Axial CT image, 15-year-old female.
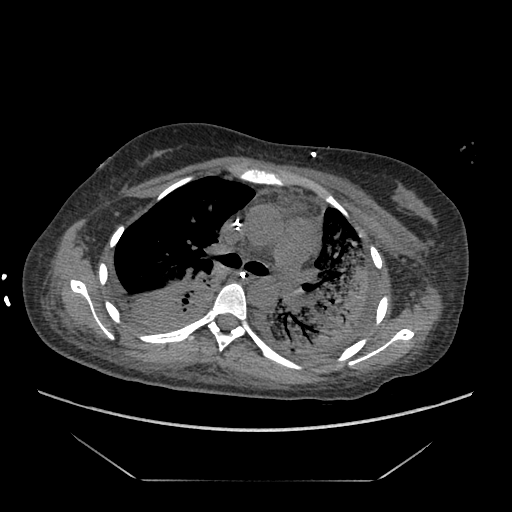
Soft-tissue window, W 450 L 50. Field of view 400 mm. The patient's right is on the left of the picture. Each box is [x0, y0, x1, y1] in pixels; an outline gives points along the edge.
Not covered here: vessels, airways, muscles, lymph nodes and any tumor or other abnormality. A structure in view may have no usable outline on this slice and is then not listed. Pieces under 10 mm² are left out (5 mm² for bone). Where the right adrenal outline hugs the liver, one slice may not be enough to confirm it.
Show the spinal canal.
At [217, 313, 236, 330].
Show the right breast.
Outline 176,124 202,124 232,130 244,135 247,151 243,155 196,161 129,187 120,187 112,182 107,173 107,164 119,149 144,133; 32.3 cm².
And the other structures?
- Right lung: outline 206,176 245,184 255,193 225,220 216,241 204,249 212,259 209,272 201,269 194,272 189,267 181,277 170,279 161,287 134,293 127,291 114,266 114,251 124,231 171,192; 56.6 cm²
- Esophagus: [228, 269, 254, 285]; 2.0 cm²
- Left lung: outline 328,207 337,209 351,223 361,239 361,247 352,258 347,275 339,282 308,291 304,288 304,285 313,282 316,277 313,260 319,248 322,217; 16.6 cm²
- Left breast: outline 349,152 384,156 421,172 456,209 463,227 460,240 445,250 424,243 342,172 342,159; 37.0 cm²
- Bones: outline 72,280 78,280 84,284 89,299 92,303 93,310 100,319 102,326 111,334 111,338 104,332 93,316 89,308 87,299 83,295 72,289 70,285 70,282; [99, 264, 107, 283]; [106, 303, 119, 321]; [110, 228, 123, 245]; outline 230,284 237,284 243,291 245,316 241,319 230,312 217,314 213,318 213,321 219,329 218,333 223,336 229,336 235,328 246,325 270,349 297,367 288,367 267,357 247,331 235,337 221,349 216,336 206,323 197,327 180,341 153,343 142,339 143,336 179,330 203,318 213,308 222,289; outline 186,178 188,179 187,181 175,187 162,197 159,196 167,188; [242, 170, 279, 183]; outline 329,197 331,197 345,212 342,212 329,202 327,199; outline 361,340 363,340 364,343 354,354 347,359 340,358 347,348; outline 403,329 407,329 413,333 409,339 394,340 376,353 353,364 350,364 351,361 363,358 377,350 379,348 380,343 388,342 400,330; [370, 248, 381, 267]; [376, 298, 387, 322]
- Skin surface: outline 178,123 212,124 278,144 369,152 404,162 431,179 457,209 467,240 467,281 463,303 455,333 443,355 427,369 392,379 358,399 270,401 177,391 119,379 73,361 47,345 30,321 22,293 24,265 30,250 72,193 106,159 137,136